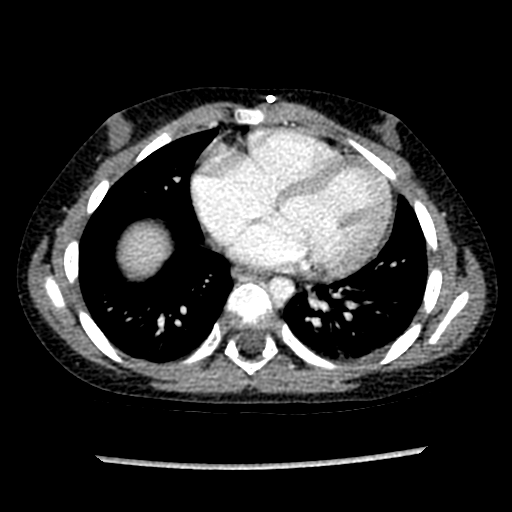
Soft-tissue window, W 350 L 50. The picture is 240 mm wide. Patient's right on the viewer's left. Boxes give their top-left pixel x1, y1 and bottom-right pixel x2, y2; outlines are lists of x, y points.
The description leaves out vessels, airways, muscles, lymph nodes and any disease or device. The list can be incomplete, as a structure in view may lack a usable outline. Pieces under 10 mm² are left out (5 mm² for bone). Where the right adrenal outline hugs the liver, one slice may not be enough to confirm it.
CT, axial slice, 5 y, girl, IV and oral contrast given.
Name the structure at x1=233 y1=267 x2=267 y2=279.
Esophagus.
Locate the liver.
Outline [143, 219, 153, 220, 168, 226, 174, 248, 169, 258, 154, 273, 144, 279, 135, 280, 128, 277, 119, 267, 116, 258, 116, 244, 119, 235, 124, 230]; 5.9 cm².
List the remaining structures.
Spinal canal: x1=239 y1=329 x2=263 y2=353
Right lung: outline [210, 130, 215, 134, 193, 161, 187, 179, 187, 194, 201, 233, 201, 238, 195, 242, 223, 259, 229, 267, 231, 287, 202, 339, 190, 340, 179, 336, 172, 343, 166, 340, 169, 321, 187, 335, 194, 333, 186, 325, 191, 318, 188, 307, 179, 303, 168, 311, 161, 308, 152, 332, 139, 340, 136, 333, 148, 321, 140, 313, 135, 314, 126, 308, 120, 315, 115, 314, 114, 306, 108, 303, 104, 292, 99, 303, 87, 302, 80, 281, 80, 243, 84, 231, 112, 187, 143, 160, 177, 140] with a hole [174, 173, 184, 174, 178, 184, 170, 179] with a hole [143, 213, 155, 213, 171, 220, 180, 247, 173, 260, 150, 284, 132, 290, 122, 283, 113, 269, 111, 245, 121, 226] with a hole [211, 271, 215, 275, 210, 283, 204, 289, 197, 288, 191, 292, 190, 288, 201, 283]; 32.8 cm²
Left lung: outline [401, 199, 413, 212, 423, 238, 425, 279, 419, 304, 394, 339, 369, 353, 354, 358, 331, 358, 317, 353, 304, 344, 283, 319, 285, 305, 295, 294, 304, 291, 310, 307, 325, 312, 329, 306, 314, 288, 326, 285, 330, 286, 333, 298, 343, 301, 346, 308, 343, 315, 347, 320, 355, 312, 367, 308, 372, 314, 389, 321, 394, 315, 384, 310, 388, 305, 383, 301, 368, 297, 358, 301, 349, 297, 366, 291, 364, 287, 352, 285, 349, 278, 369, 264, 373, 263, 375, 272, 385, 263, 377, 258, 392, 236] with a hole [402, 257, 406, 258, 403, 264, 391, 269, 387, 266, 391, 260]; 21.3 cm²
Heart: outline [254, 126, 315, 133, 350, 150, 383, 176, 389, 188, 391, 211, 383, 240, 366, 264, 339, 279, 317, 282, 248, 267, 226, 254, 210, 238, 194, 208, 190, 189, 192, 170, 217, 139, 239, 128]; 53.4 cm²
Right breast: outline [185, 89, 198, 89, 205, 95, 193, 108, 134, 139, 108, 157, 71, 200, 63, 204, 56, 200, 52, 189, 57, 179, 80, 147, 99, 127, 129, 108]; 10.8 cm²
Left breast: outline [298, 90, 328, 94, 394, 117, 405, 125, 432, 154, 441, 167, 443, 177, 435, 179, 423, 174, 395, 150, 295, 100, 293, 93]; 8.5 cm²
Bones: x1=46 y1=279 x2=63 y2=305; x1=64 y1=243 x2=78 y2=280; outline [83, 313, 86, 314, 92, 320, 103, 334, 110, 347, 119, 358, 118, 361, 105, 354, 89, 337, 82, 326, 81, 314]; x1=87 y1=181 x2=108 y2=211; outline [164, 133, 168, 135, 170, 140, 153, 150, 142, 159, 138, 160, 137, 158, 141, 151, 157, 137]; x1=191 y1=324 x2=219 y2=361; outline [269, 339, 273, 342, 277, 351, 262, 366, 250, 374, 238, 365, 225, 352, 228, 344, 230, 342, 233, 342, 237, 350, 237, 358, 240, 361, 249, 364, 258, 363, 265, 359, 263, 351, 266, 346, 266, 342]; x1=228 y1=283 x2=271 y2=322; x1=236 y1=108 x2=262 y2=123; outline [284, 325, 307, 350, 315, 356, 326, 361, 330, 365, 316, 365, 298, 355, 283, 338, 282, 327]; outline [351, 140, 379, 158, 392, 170, 395, 175, 392, 178, 390, 178, 381, 172, 353, 146, 350, 142]; outline [416, 325, 419, 328, 419, 331, 412, 343, 396, 358, 386, 363, 382, 363, 393, 344, 408, 330]; outline [416, 203, 420, 203, 426, 209, 432, 220, 436, 235, 435, 247, 427, 240, 424, 235, 415, 211]; x1=424 y1=271 x2=441 y2=311; outline [464, 292, 466, 292, 468, 295, 466, 302, 462, 308, 449, 321, 436, 341, 434, 343, 431, 343, 430, 338, 443, 321, 454, 300]
Skin surface: outline [204, 86, 302, 88, 329, 92, 388, 112, 420, 139, 471, 210, 486, 239, 495, 267, 497, 301, 493, 318, 478, 347, 459, 368, 422, 387, 372, 401, 319, 405, 208, 405, 130, 397, 102, 390, 73, 375, 47, 351, 24, 314, 16, 283, 22, 237, 38, 202, 77, 149, 112, 115, 162, 94]